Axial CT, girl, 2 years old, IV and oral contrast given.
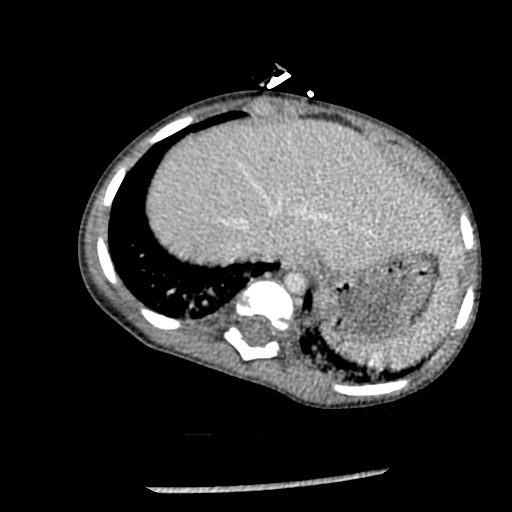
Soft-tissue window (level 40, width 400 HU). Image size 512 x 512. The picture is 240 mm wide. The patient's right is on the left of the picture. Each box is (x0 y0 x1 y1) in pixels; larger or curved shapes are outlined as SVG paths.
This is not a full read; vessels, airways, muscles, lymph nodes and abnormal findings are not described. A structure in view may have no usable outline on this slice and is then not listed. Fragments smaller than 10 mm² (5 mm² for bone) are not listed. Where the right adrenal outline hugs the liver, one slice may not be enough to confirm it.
On this slice:
| Structure | Location |
|---|---|
| Right lung | outline M232 109L241 111L243 115L188 136L165 157L149 191L150 222L160 241L181 258L200 263L261 260L273 262L277 268L249 283L227 308L209 318L192 321L168 317L137 302L120 282L106 242L108 210L126 172L149 146L204 116Z |
| Liver | outline M288 119L326 122L348 128L365 136L396 159L426 188L439 207L442 217L439 246L395 249L335 274L328 270L322 259L304 251L196 264L166 249L154 232L147 214V203L155 173L168 152L182 140L218 126Z |
| Spinal canal | outline M255 316L265 318L271 326V337L269 341L264 345L255 346L249 344L246 341L242 332L244 322L248 318Z |
| Left lung | outline M309 327L317 328L324 339L336 352L364 367L369 373V378L360 382L352 381L338 373L320 369L300 351L298 346L300 335Z; (304 297 311 307); (383 371 395 379) |
| Spleen | outline M442 260L453 262L458 268L461 301L446 334L423 357L399 368L366 367L344 357L327 341L323 330L325 323L357 334L390 333L413 323L424 313L433 297Z |
| Skeleton | (97 239 115 281); (103 168 124 204); (143 310 177 329); (150 117 190 141); outline M231 328L237 330L240 335V338L250 347H265L267 344L275 342L278 346L275 355L270 357L252 358L247 360L244 359L240 352L225 337L226 332H228Z; outline M260 281L274 282L282 287L289 295L292 304L291 314L288 318H278L280 322L286 324L287 326L285 328L282 329L274 326L271 320L263 314L254 313L252 315H245L238 312V305L249 306V297L244 292L252 284Z; outline M398 381H405V383L402 387L398 389L381 394L352 395L342 393L335 388L336 385L354 387Z; (455 289 473 327); (460 215 473 248) |
| Outer skin contour | outline M256 89H280L302 94L377 118L432 151L461 186L473 212L480 241L479 304L471 330L453 361L422 389L400 399L368 407L323 409L304 405L266 387L146 345L112 319L88 291L78 260L79 230L90 196L110 164L135 139L171 114L208 98Z |